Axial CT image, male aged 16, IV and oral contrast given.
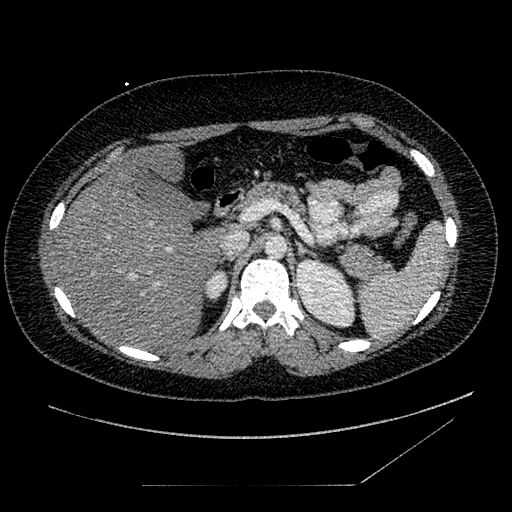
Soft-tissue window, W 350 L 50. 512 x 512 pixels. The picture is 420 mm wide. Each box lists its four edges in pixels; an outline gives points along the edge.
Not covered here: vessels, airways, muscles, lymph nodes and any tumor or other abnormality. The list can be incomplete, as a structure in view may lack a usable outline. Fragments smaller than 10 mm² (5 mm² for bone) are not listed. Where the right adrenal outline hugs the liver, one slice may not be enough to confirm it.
On this slice:
| Organ or tissue | Where |
|---|---|
| Spinal canal | left=253, top=301, right=274, bottom=318 |
| Liver | outline (166, 144) (174, 146) (183, 155) (181, 181) (173, 183) (147, 169) (133, 168) (126, 176) (128, 191) (152, 212) (190, 223) (193, 233) (221, 222) (235, 226) (223, 239) (220, 261) (205, 278) (199, 327) (189, 343) (172, 354) (125, 345) (90, 324) (68, 300) (55, 261) (58, 228) (83, 190) (127, 156) |
| Gallbladder | outline (134, 170) (143, 170) (153, 174) (194, 201) (208, 202) (210, 205) (208, 212) (195, 221) (189, 221) (150, 208) (129, 187) (129, 173) |
| Spleen | outline (434, 220) (442, 224) (444, 246) (443, 263) (435, 284) (422, 303) (400, 325) (381, 335) (369, 336) (362, 323) (356, 288) (372, 278) (398, 273) (410, 258) (423, 228) |
| Pancreas | outline (265, 181) (284, 183) (292, 186) (301, 200) (304, 209) (298, 211) (285, 201) (277, 198) (270, 198) (260, 202) (255, 201) (252, 196) (252, 189) (257, 184); left=339, top=243, right=393, bottom=278 |
| Duodenum | outline (239, 186) (241, 186) (244, 189) (239, 200) (227, 214) (222, 217) (216, 216) (214, 213) (214, 206) (217, 198) (227, 190) |
| Small intestine | outline (383, 168) (397, 168) (400, 173) (400, 188) (394, 206) (397, 217) (394, 229) (386, 235) (354, 235) (336, 246) (318, 245) (308, 216) (305, 183) (324, 176) (360, 182) (376, 178) |
| Large intestine | left=189, top=146, right=217, bottom=193; outline (319, 133) (340, 134) (352, 140) (375, 138) (383, 141) (398, 151) (397, 165) (382, 165) (371, 172) (367, 172) (358, 167) (313, 163) (306, 157) (305, 144) (311, 136); outline (409, 208) (417, 212) (417, 224) (405, 245) (399, 249) (396, 249) (392, 246) (391, 241) (398, 230) (402, 213) |
| Left adrenal gland | outline (295, 238) (304, 246) (315, 252) (316, 255) (312, 256) (309, 254) (305, 254) (302, 258) (298, 258) (299, 250) (295, 243) |
| Right kidney | left=206, top=270, right=227, bottom=301 |
| Left kidney | outline (304, 259) (323, 262) (339, 271) (349, 287) (353, 299) (354, 318) (350, 325) (338, 327) (325, 323) (314, 317) (304, 306) (296, 283) (296, 266) |
| Skeleton | outline (60, 204) (63, 206) (61, 218) (56, 226) (51, 227) (50, 221) (52, 215); outline (57, 288) (61, 290) (65, 295) (71, 306) (73, 314) (69, 314) (61, 306) (55, 293); outline (123, 346) (147, 352) (154, 355) (156, 359) (150, 360) (133, 357) (124, 353) (120, 349); outline (269, 259) (284, 268) (287, 274) (288, 297) (297, 303) (303, 316) (302, 318) (294, 317) (297, 326) (293, 332) (290, 334) (279, 322) (262, 325) (251, 321) (242, 327) (231, 323) (221, 329) (220, 326) (230, 310) (232, 301) (241, 295) (241, 281) (245, 269) (257, 260) with a hole (264, 300) (269, 300) (276, 307) (275, 313) (267, 321) (262, 320) (252, 310) (256, 303); left=340, top=340, right=369, bottom=351; outline (413, 152) (418, 152) (424, 156) (431, 164) (433, 172) (430, 175) (427, 174) (417, 162) (413, 155); outline (435, 292) (439, 293) (439, 297) (433, 307) (426, 315) (417, 322) (415, 322) (421, 309); left=446, top=219, right=456, bottom=245 |
| Outer skin contour | outline (292, 69) (338, 72) (386, 86) (431, 117) (465, 152) (487, 191) (497, 228) (493, 286) (485, 310) (471, 334) (439, 362) (390, 383) (344, 395) (279, 402) (187, 403) (133, 395) (67, 371) (41, 354) (23, 333) (12, 310) (2, 271) (2, 246) (18, 194) (43, 156) (84, 115) (129, 88) (190, 74) |